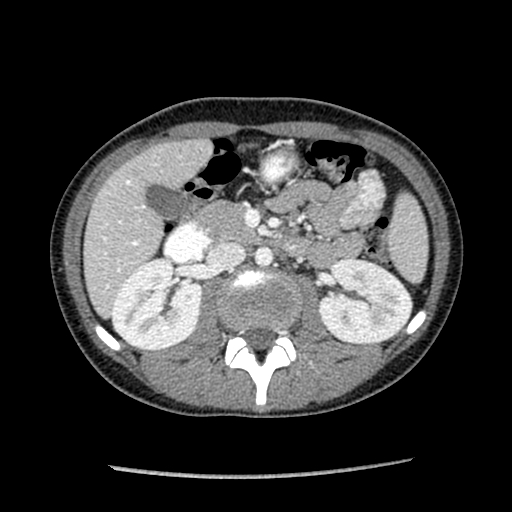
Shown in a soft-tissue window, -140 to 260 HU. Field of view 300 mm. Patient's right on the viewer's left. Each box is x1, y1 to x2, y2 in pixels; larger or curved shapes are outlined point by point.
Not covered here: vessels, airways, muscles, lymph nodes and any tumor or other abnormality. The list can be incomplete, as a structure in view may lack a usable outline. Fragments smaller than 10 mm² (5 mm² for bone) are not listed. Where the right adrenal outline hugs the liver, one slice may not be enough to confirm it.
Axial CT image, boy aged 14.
Structures:
Liver: outline [198, 138, 211, 141, 210, 155, 182, 185, 173, 187, 150, 182, 143, 187, 145, 205, 163, 222, 161, 238, 153, 255, 123, 278, 111, 300, 108, 317, 101, 316, 90, 298, 83, 263, 86, 229, 96, 193, 112, 174, 148, 148]
Right kidney: outline [155, 259, 171, 262, 171, 287, 186, 281, 201, 286, 199, 309, 195, 327, 185, 339, 162, 349, 143, 349, 130, 345, 118, 335, 112, 326, 111, 316, 116, 295, 126, 278, 138, 267]
Gallbladder: x1=143 y1=183 x2=186 y2=219
Duodenum: x1=163 y1=220 x2=211 y2=264
Large bowel: outline [225, 135, 230, 135, 233, 138, 236, 151, 243, 160, 238, 175, 225, 188, 218, 199, 206, 203, 190, 218, 179, 222, 172, 231, 165, 232, 166, 223, 177, 220, 187, 209, 190, 197, 184, 186, 212, 157, 214, 153, 213, 138]; x1=304 y1=139 x2=370 y2=184; x1=362 y1=214 x2=391 y2=260
Pancreas: x1=195 y1=201 x2=258 y2=245
Stomach: x1=260 y1=151 x2=297 y2=183
Small bowel: outline [371, 168, 379, 172, 386, 194, 382, 211, 357, 229, 361, 243, 358, 255, 336, 259, 325, 268, 315, 268, 305, 257, 280, 255, 267, 244, 268, 239, 287, 232, 314, 240, 325, 239, 312, 226, 308, 211, 303, 207, 278, 213, 263, 205, 266, 200, 280, 194, 292, 180, 317, 178, 335, 189, 352, 182]
Left kidney: outline [346, 260, 379, 266, 393, 275, 409, 295, 409, 316, 390, 337, 372, 343, 347, 341, 335, 335, 322, 319, 320, 302, 323, 298, 340, 295, 362, 299, 356, 291, 342, 285, 333, 273, 332, 266]
Spleen: outline [403, 190, 413, 195, 417, 200, 423, 214, 427, 233, 426, 267, 424, 275, 417, 285, 406, 278, 397, 268, 388, 241, 396, 204]
Bone: x1=96 y1=326 x2=119 y2=349; outline [237, 337, 241, 338, 246, 343, 244, 346, 248, 349, 249, 353, 253, 354, 255, 361, 260, 366, 264, 364, 267, 355, 272, 348, 277, 345, 276, 340, 280, 337, 286, 337, 291, 342, 295, 351, 293, 360, 285, 366, 277, 367, 272, 372, 266, 389, 266, 400, 263, 404, 256, 403, 257, 388, 250, 374, 243, 368, 230, 367, 225, 361, 228, 342]; x1=236 y1=271 x2=264 y2=285; x1=407 y1=312 x2=425 y2=332
Body surface (skin): outline [212, 96, 299, 97, 355, 110, 389, 125, 410, 139, 442, 176, 461, 226, 463, 261, 459, 286, 447, 319, 430, 348, 409, 372, 382, 391, 340, 409, 301, 417, 181, 415, 142, 403, 115, 388, 91, 365, 75, 342, 60, 310, 50, 269, 52, 224, 67, 186, 90, 156, 120, 131, 173, 104]